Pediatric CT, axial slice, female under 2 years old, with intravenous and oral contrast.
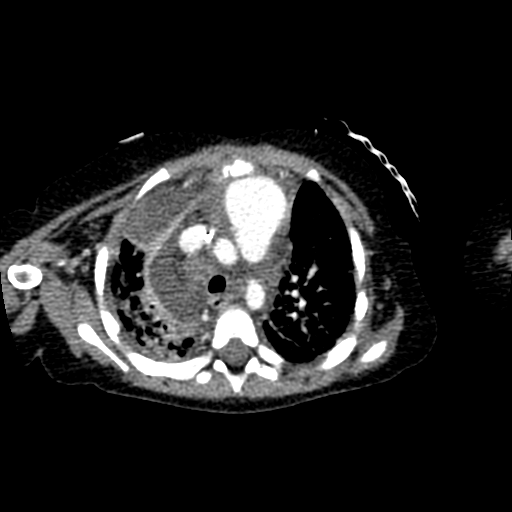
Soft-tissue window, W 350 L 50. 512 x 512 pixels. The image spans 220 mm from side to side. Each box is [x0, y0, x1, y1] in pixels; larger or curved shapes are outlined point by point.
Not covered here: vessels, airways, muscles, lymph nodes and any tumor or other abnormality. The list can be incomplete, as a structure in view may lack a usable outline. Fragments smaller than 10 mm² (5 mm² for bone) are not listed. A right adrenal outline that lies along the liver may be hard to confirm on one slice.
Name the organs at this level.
Spinal canal, right lung, left lung and esophagus.
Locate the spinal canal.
At [221, 340, 248, 366].
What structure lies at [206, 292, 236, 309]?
Esophagus.
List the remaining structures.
Right lung: outline 124,239 130,241 143,254 142,276 144,284 142,302 150,319 152,332 150,335 139,339 129,333 120,322 108,287 110,265 121,241; [176, 339, 191, 353]
Left lung: outline 306,182 315,183 324,192 343,222 350,245 355,296 349,320 335,342 313,358 300,361 280,352 268,338 265,326 272,323 272,314 283,297 289,297 298,310 306,303 297,287 282,283 292,263 290,228 294,200
Bones: [7, 264, 42, 288]; outline 81,324 87,324 95,332 103,344 127,366 127,369 124,370 96,345 83,339 78,333 78,327; [95, 247, 108, 294]; [101, 310, 119, 342]; outline 129,353 136,353 156,362 165,363 179,363 201,357 208,357 208,361 191,377 180,379 164,375 160,376 145,374 132,363 127,355; outline 163,168 166,170 169,176 153,185 138,197 145,183 153,175; [196, 372, 210, 383]; [212, 309, 257, 348]; outline 217,360 221,361 224,364 227,372 231,376 240,378 244,377 238,391 234,390 231,382 222,371 219,371 214,368 214,363; [232, 160, 252, 176]; [245, 358, 277, 380]; [259, 346, 281, 365]; [322, 337, 355, 368]; [350, 230, 364, 278]; [355, 292, 367, 319]; [362, 342, 385, 361]
Skin surface: outline 284,128 318,130 342,138 364,153 378,171 389,214 411,252 435,317 432,346 419,362 386,381 368,387 270,411 228,414 175,407 64,383 21,352 1,305 4,300 0,280 3,218 28,205 58,178 131,136 164,131 246,135; [462, 209, 510, 303]